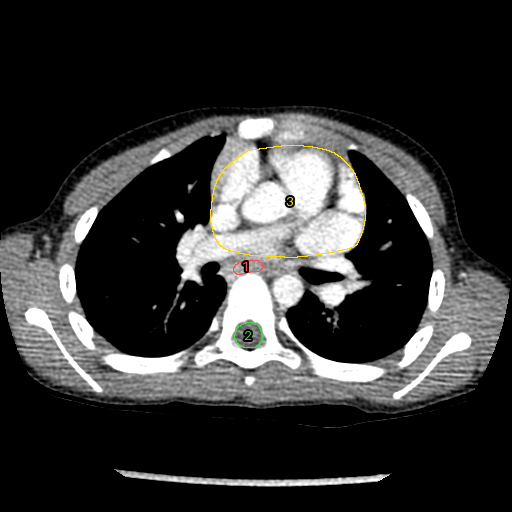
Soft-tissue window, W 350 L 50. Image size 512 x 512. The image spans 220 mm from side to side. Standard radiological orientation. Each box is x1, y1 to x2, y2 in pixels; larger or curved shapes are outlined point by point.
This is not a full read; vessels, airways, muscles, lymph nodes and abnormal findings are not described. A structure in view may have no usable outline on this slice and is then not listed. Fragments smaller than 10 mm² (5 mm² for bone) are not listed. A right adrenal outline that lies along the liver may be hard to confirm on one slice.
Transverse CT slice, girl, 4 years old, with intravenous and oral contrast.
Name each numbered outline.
1: esophagus
2: spinal canal
3: heart
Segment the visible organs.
The right lung is at outline [218, 136, 223, 137, 223, 143, 209, 172, 209, 214, 205, 222, 191, 222, 179, 233, 174, 257, 181, 270, 162, 323, 166, 325, 175, 308, 182, 310, 186, 306, 186, 301, 180, 299, 180, 293, 188, 282, 198, 286, 204, 284, 202, 269, 211, 262, 217, 265, 216, 274, 225, 284, 223, 298, 206, 330, 184, 348, 165, 355, 137, 355, 125, 351, 88, 320, 76, 286, 76, 265, 82, 244, 99, 213, 140, 174, 202, 138] with a hole [175, 208, 184, 214, 186, 220, 182, 226, 173, 217]. The heart is at outline [281, 145, 326, 149, 350, 166, 365, 204, 364, 225, 356, 245, 328, 253, 284, 257, 249, 255, 230, 251, 218, 244, 210, 222, 212, 194, 218, 176, 249, 149]. Esophagus: x1=233 y1=260 x2=263 y2=274. Spinal canal: x1=234 y1=322 x2=262 y2=347. The left lung is at outline [352, 152, 366, 158, 406, 202, 427, 243, 431, 273, 425, 304, 413, 332, 404, 343, 378, 357, 341, 361, 321, 355, 303, 343, 290, 326, 288, 312, 306, 299, 313, 298, 315, 301, 310, 305, 307, 316, 309, 318, 318, 306, 319, 314, 333, 335, 341, 328, 340, 308, 346, 299, 368, 288, 374, 281, 362, 273, 349, 256, 362, 242, 368, 218, 366, 193, 350, 157] with a hole [389, 238, 394, 245, 385, 252, 378, 252, 379, 243]. Bones: outline [33, 307, 44, 311, 51, 323, 51, 326, 55, 334, 66, 352, 73, 358, 73, 360, 81, 369, 100, 387, 100, 391, 96, 391, 63, 356, 63, 352, 52, 335, 47, 330, 43, 327, 30, 323, 26, 319, 25, 313, 30, 308]; x1=59 y1=265 x2=75 y2=301; x1=69 y1=313 x2=93 y2=348; x1=74 y1=208 x2=96 y2=241; x1=106 y1=354 x2=180 y2=374; x1=153 y1=151 x2=168 y2=161; outline [245, 275, 260, 277, 264, 282, 265, 298, 274, 316, 273, 328, 276, 340, 285, 350, 290, 350, 298, 356, 297, 367, 292, 368, 274, 359, 254, 367, 244, 367, 222, 357, 202, 365, 196, 362, 199, 352, 214, 345, 220, 339, 230, 291, 234, 282] with a hole [248, 318, 261, 325, 267, 338, 264, 348, 250, 352, 233, 347, 229, 340, 235, 326]; x1=212 y1=321 x2=217 y2=328; x1=240 y1=119 x2=272 y2=137; x1=246 y1=378 x2=253 y2=383; x1=279 y1=318 x2=294 y2=338; outline [304, 349, 324, 359, 334, 362, 360, 364, 375, 367, 381, 370, 381, 373, 373, 379, 366, 381, 349, 381, 326, 377, 317, 373, 317, 370, 313, 366, 314, 364, 312, 359]; outline [459, 333, 466, 334, 471, 340, 470, 344, 464, 349, 451, 352, 444, 356, 411, 389, 398, 398, 395, 398, 394, 394, 416, 379, 425, 370, 452, 336]; outline [427, 326, 429, 326, 432, 329, 432, 333, 427, 343, 410, 363, 401, 366, 399, 363, 405, 356, 406, 345, 417, 332]; x1=407 y1=195 x2=432 y2=236; x1=429 y1=271 x2=444 y2=310. Skin surface at outline [290, 104, 340, 108, 380, 120, 418, 142, 442, 168, 467, 240, 510, 277, 510, 305, 490, 357, 474, 385, 452, 399, 407, 414, 388, 416, 331, 405, 264, 410, 179, 404, 105, 406, 59, 393, 40, 383, 24, 363, 1, 305, 4, 301, 0, 282, 1, 229, 39, 212, 84, 157, 134, 127, 195, 108].